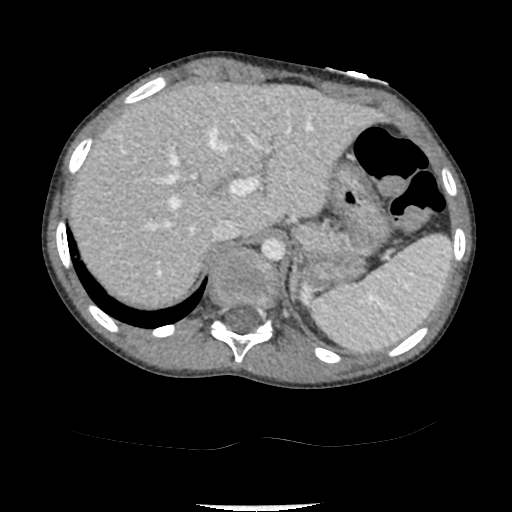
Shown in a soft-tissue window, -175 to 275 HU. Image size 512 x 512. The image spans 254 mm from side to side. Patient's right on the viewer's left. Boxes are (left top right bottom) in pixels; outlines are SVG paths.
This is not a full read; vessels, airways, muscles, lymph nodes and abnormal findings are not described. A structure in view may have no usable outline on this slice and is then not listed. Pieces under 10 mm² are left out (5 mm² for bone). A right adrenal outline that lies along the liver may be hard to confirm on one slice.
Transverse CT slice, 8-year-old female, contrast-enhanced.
Anatomy:
- Spinal canal: (224 304 260 333)
- Right lung: (68 235 76 253); outline M76 260L84 266L87 273L110 298L126 308H131L140 312H157L181 304L196 291H200V297L188 313L172 323H166L156 327L133 325L107 313L90 296L82 284L74 266V261Z
- Liver: outline M214 81L305 86L333 100L374 108L386 117L363 126L335 161L329 173L323 207L317 215H285L247 236L214 244L206 252L192 285L184 294L161 306L133 305L108 291L80 255L70 221L80 171L100 134L125 110L167 90Z
- Spleen: outline M435 232H441L449 239V273L437 301L410 333L390 345L360 353L345 349L316 325L308 307L317 297L339 285L365 278L406 246Z
- Stomach: outline M342 160L351 162L369 180L389 218L391 231L383 245L366 258L365 274L336 283L312 284L302 276V267L306 261L342 258L353 247L350 233L333 211L330 199L332 176L336 165Z
- Pancreas: (292 220 351 258)
- Large intestine: outline M370 125L383 126L412 140L431 163L445 198L446 209L416 233L394 227L377 187L352 155L350 145L353 139Z
- Left adrenal gland: (289 253 299 302)
- Left kidney: (299 282 313 305)
- Bones: (56 223 69 266); outline M84 140H91L90 148L82 164L78 169L72 172L69 168L70 158L77 146Z; (89 306 117 331); outline M157 78H162L164 81V85L159 90L135 102H126V98L131 93L149 81Z; (153 325 174 337); outline M216 321L225 326L227 330L238 335L255 333L260 326L269 321L271 327V335L268 339L254 344L249 348L243 355L241 361L238 362L235 359V355L231 347L226 342L219 340L212 335V325Z; (315 347 339 363); (389 328 426 355); (442 169 456 195); (453 229 465 259)
- Skin surface: outline M209 51L239 52L362 73L394 88L430 123L467 185L475 219V251L463 295L449 325L436 343L418 359L379 377L323 388L281 387L229 375L173 377L148 371L116 355L96 340L70 312L50 277L42 248L46 197L66 142L93 109L127 83L173 60Z